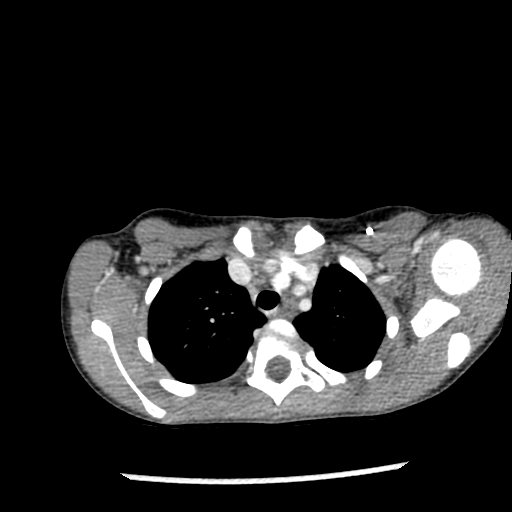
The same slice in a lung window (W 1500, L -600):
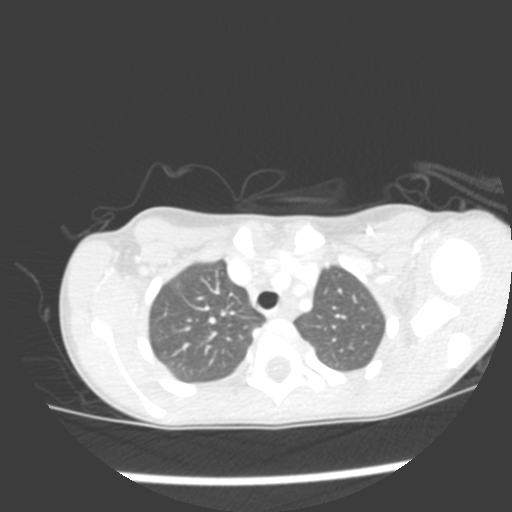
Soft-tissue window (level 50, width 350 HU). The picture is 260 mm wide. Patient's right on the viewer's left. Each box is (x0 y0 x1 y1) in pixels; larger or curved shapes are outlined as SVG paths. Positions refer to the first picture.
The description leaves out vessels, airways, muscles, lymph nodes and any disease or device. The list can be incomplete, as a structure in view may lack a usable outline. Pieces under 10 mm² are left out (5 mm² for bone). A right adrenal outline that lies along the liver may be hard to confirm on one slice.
Axial CT, female, 7 years old, IV and oral contrast given.
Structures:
Spinal canal at (268 358 289 378). Right lung at outline M219 258L226 262L231 279L251 295L271 290L277 293L279 301L266 312L265 323L253 333V342L245 358L231 375L214 382L186 383L171 375L154 356L147 336L148 310L164 282L184 266L195 260Z. Left lung: outline M331 266L342 268L368 290L385 321L383 334L369 361L362 367L346 371L321 361L316 349L294 324L299 316L312 308L320 273Z. Esophagus: (279 300 297 317). The bones are at outline M95 319L105 323L109 327L112 333L115 351L123 368L140 392L148 400L165 412L161 417H156L147 411L139 396L127 382L117 366L107 342L92 331L91 323Z; (138 337 152 362); (145 278 161 303); outline M161 379H172L184 384L191 385L194 389V392L188 396H179L167 390L160 383Z; outline M242 227L247 228L250 232L251 248L253 251V255L250 257L242 253L236 247L233 241L239 229Z; outline M267 336H273L277 340L285 342L290 350L299 355L301 363L323 380L324 386L319 391L314 390L308 385L296 386L277 404L264 391L250 385L247 379L254 372L253 368L258 345L261 339Z with a hole M277 354H281L289 359L291 364L290 374L281 383L267 379L263 370L266 362Z; (269 320 294 336); outline M306 225H308L319 233L323 237L324 241L322 244L308 252L296 253V234Z; outline M310 351L313 352L314 356L320 363L340 373L345 380L337 384H330L318 371L311 367L306 361V354Z; (340 256 366 281); (365 360 381 378); (387 316 398 337); outline M434 298L452 304L458 308L459 312L457 315L450 317L438 328L422 338L415 333L411 321L426 302Z; outline M455 239L468 243L475 250L478 256L480 273L479 279L470 289L459 294H450L444 291L434 280L432 261L436 252L445 243Z; outline M455 333L464 334L469 340L470 347L464 358L457 365L450 367L447 363L448 344L451 336Z. Skin surface: outline M382 206H410L433 212H480L510 227V302L497 335L452 385L434 397L406 411L375 419L169 428L153 425L114 407L85 381L74 365L62 331L61 292L70 260L88 238L115 230L140 214L159 208L212 215L337 217Z.